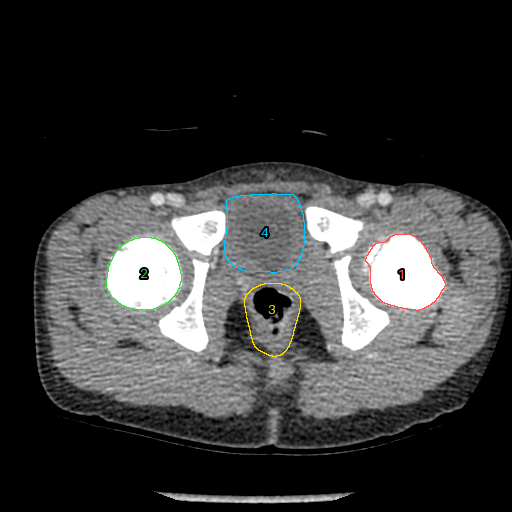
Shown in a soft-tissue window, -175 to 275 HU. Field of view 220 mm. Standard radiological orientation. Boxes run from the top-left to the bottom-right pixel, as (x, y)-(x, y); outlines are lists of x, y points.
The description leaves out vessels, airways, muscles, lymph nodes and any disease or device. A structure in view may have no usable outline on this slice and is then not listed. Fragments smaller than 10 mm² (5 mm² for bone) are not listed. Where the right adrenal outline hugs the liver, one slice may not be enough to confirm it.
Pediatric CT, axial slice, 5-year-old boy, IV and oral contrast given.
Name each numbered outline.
1: left proximal femur
2: right femoral head
3: rectum
4: urinary bladder
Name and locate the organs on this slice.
[{"structure": "urinary bladder", "location": ["outline (272, 193) (293, 194) (300, 204) (304, 221) (301, 256) (293, 267) (285, 271) (241, 270) (232, 265) (224, 253) (226, 200) (240, 195)"], "area": "10.7 cm²"},
{"structure": "rectum", "location": ["outline (264, 283) (285, 284) (297, 292) (300, 297) (299, 313) (289, 346) (282, 354) (276, 356) (268, 355) (254, 346) (244, 306) (246, 294) (252, 288)"], "area": "6.0 cm²"},
{"structure": "right femoral head", "location": ["outline (139, 237) (151, 237) (164, 242) (175, 254) (181, 273) (181, 281) (175, 295) (165, 304) (153, 309) (133, 309) (121, 305) (111, 297) (106, 288) (108, 266) (115, 251) (125, 242)"], "area": "8.2 cm²"},
{"structure": "left proximal femur", "location": ["outline (394, 234) (411, 234) (419, 239) (445, 282) (436, 300) (422, 309) (407, 309) (384, 303) (372, 291) (366, 255) (375, 243) (384, 242)"], "area": "8.2 cm²"},
{"structure": "other bones", "location": ["outline (193, 260) (207, 262) (209, 265) (205, 275) (201, 309) (208, 341) (205, 347) (198, 352) (164, 335) (159, 327) (159, 321) (187, 299) (193, 286)", "(171, 210)-(225, 255)", "(306, 206)-(362, 252)", "outline (346, 255) (350, 256) (348, 277) (352, 287) (372, 305) (384, 311) (389, 319) (389, 322) (367, 344) (355, 350) (346, 347) (341, 340) (344, 322) (343, 306) (334, 267) (334, 262)", "(363, 266)-(369, 272)"]},
{"structure": "skin surface", "location": ["outline (255, 162) (306, 164) (373, 182) (443, 186) (478, 200) (510, 227) (511, 271) (507, 299) (510, 303) (489, 359) (475, 386) (458, 407) (436, 419) (386, 437) (342, 447) (294, 450) (232, 448) (177, 439) (79, 415) (51, 399) (38, 372) (33, 309) (36, 253) (50, 225) (69, 208) (99, 192) (184, 181)"]}]